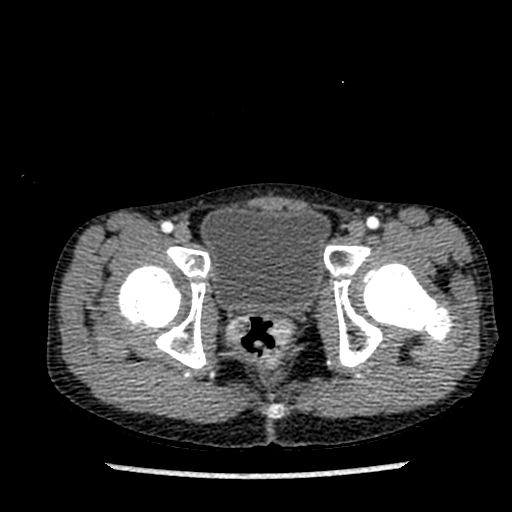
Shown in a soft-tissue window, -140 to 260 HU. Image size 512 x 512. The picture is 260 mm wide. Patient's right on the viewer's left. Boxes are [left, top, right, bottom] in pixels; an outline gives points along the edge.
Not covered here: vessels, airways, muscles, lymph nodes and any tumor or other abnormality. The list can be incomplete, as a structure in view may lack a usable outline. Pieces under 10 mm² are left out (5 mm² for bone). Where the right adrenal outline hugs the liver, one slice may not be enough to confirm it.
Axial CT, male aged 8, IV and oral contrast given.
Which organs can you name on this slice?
Right femoral head, urinary bladder, rectum and left proximal femur.
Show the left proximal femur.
Outline 387,264 400,264 409,269 426,295 447,317 450,326 443,339 384,321 371,313 364,296 364,280 372,270.
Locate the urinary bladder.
Outline 219,209 309,211 327,219 329,232 322,250 321,287 312,305 295,311 260,309 235,312 224,311 219,306 212,284 212,255 202,232 206,218.
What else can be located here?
Right femoral head: outline 147,265 163,270 179,292 177,310 172,319 162,326 148,326 132,322 122,314 119,306 119,294 125,279 136,268
Rectum: outline 254,314 276,314 284,316 291,323 292,338 285,360 280,366 264,372 254,371 247,367 235,353 228,338 228,328 233,320
Other bones: outline 193,282 196,284 202,282 205,285 201,303 200,337 206,363 200,368 193,368 182,363 167,352 161,350 156,343 156,340 163,333 168,332 173,327 177,327 189,315 192,300 191,284; outline 175,246 190,248 207,253 209,258 209,269 207,271 206,276 200,277 196,275 190,277 185,274 172,259 170,257 169,258 167,250 170,247; outline 329,245 362,246 369,248 369,254 365,257 364,260 351,275 347,273 341,273 336,276 330,271 324,261 324,252; outline 348,279 350,282 347,286 347,298 353,311 369,324 378,328 382,335 382,339 371,354 362,362 352,367 343,365 339,358 339,324 333,289 333,283 335,281 340,282
Skin surface: outline 267,182 313,186 353,198 434,206 455,214 471,228 489,265 496,320 493,349 471,391 439,417 375,441 346,447 263,447 242,451 215,449 136,433 89,413 64,397 48,372 46,343 52,277 71,235 90,219 113,210 178,200 230,186